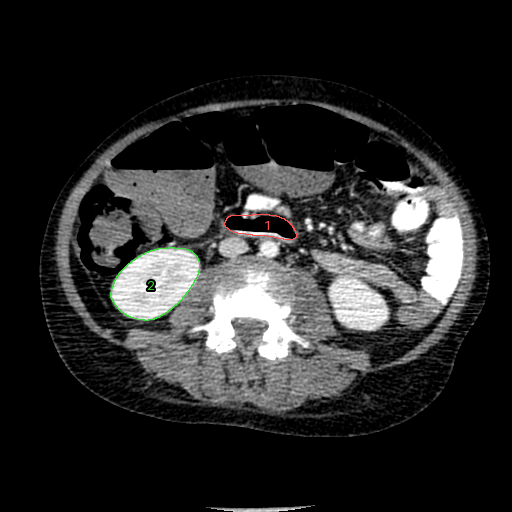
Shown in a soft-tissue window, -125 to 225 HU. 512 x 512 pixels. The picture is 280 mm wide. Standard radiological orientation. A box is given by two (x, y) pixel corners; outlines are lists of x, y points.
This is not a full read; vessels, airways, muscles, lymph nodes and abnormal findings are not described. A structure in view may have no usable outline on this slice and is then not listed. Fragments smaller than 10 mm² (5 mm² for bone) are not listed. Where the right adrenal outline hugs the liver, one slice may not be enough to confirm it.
Transverse CT slice, male, 12 years old, IV and oral contrast given.
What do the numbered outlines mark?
1: duodenum
2: right kidney
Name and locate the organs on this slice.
- Duodenum: (224, 214)-(296, 239); about 4.2 cm² on this slice
- Small intestine: (242, 193)-(291, 217); outline (374, 136) (392, 141) (425, 166) (442, 185) (455, 210) (462, 234) (461, 268) (455, 291) (446, 303) (411, 305) (357, 275) (323, 271) (312, 260) (312, 249) (356, 256) (388, 266) (404, 283) (411, 280) (418, 261) (415, 254) (359, 247) (348, 235) (353, 223) (363, 218) (378, 217) (389, 206) (386, 197) (348, 176) (346, 170); about 42.8 cm² on this slice
- Large intestine: outline (282, 102) (311, 104) (367, 126) (368, 134) (359, 151) (352, 159) (335, 167) (333, 181) (327, 189) (307, 197) (293, 198) (261, 189) (234, 171) (224, 170) (220, 174) (213, 221) (199, 241) (146, 247) (110, 276) (98, 275) (85, 267) (75, 236) (76, 211) (92, 181) (115, 154) (143, 135) (179, 118) (225, 108); (396, 307)-(428, 331); about 82.5 cm² on this slice
- Right kidney: outline (168, 247) (188, 249) (198, 258) (198, 274) (189, 290) (170, 310) (154, 319) (137, 319) (121, 312) (110, 297) (118, 273) (141, 254); about 14.1 cm² on this slice
- Left kidney: (328, 275)-(388, 330); about 7.3 cm² on this slice
- Skeleton: outline (251, 284) (259, 286) (274, 300) (275, 304) (290, 309) (281, 319) (301, 342) (291, 339) (287, 343) (287, 354) (281, 358) (269, 359) (259, 352) (259, 347) (267, 343) (262, 339) (269, 327) (269, 323) (264, 319) (249, 316) (233, 317) (230, 320) (234, 331) (231, 339) (235, 345) (223, 352) (218, 352) (206, 344) (209, 335) (206, 329) (194, 329) (206, 326) (215, 319) (217, 314) (214, 298) (216, 296) (222, 299) (230, 298) (238, 290)
- Outer skin contour: outline (254, 74) (330, 80) (367, 92) (397, 108) (424, 129) (449, 156) (481, 213) (490, 257) (489, 284) (481, 311) (461, 345) (441, 392) (415, 416) (388, 429) (351, 437) (304, 437) (149, 417) (118, 407) (87, 389) (65, 366) (52, 342) (40, 292) (40, 251) (54, 202) (72, 173) (107, 136) (145, 108) (200, 84)